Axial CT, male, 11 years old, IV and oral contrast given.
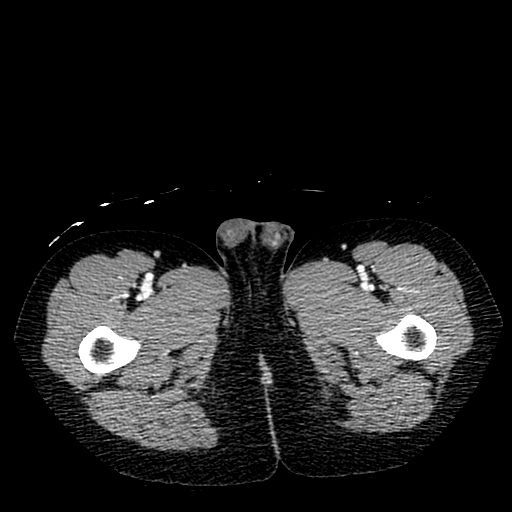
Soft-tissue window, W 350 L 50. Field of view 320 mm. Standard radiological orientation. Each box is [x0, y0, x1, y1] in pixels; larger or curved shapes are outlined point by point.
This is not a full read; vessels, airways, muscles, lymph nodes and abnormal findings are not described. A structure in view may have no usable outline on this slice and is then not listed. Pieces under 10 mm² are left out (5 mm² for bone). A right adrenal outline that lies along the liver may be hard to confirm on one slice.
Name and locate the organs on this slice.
| Label | Position |
|---|---|
| Gonads (testes) | [218, 219, 250, 248]; [259, 223, 287, 248] |
| Right proximal femur | [77, 324, 140, 375] |
| Left proximal femur | [376, 314, 436, 360] |
| Skin surface | outline 235,218 283,224 298,244 346,222 407,218 445,231 471,257 497,306 499,332 489,359 463,404 438,434 408,460 385,471 347,477 311,478 281,470 262,481 243,485 199,487 155,483 131,477 107,463 80,441 50,407 20,354 16,324 32,282 54,252 75,238 109,230 164,232 210,250 220,227 |